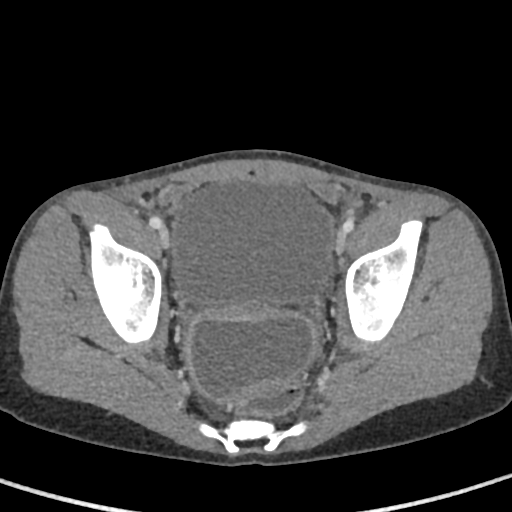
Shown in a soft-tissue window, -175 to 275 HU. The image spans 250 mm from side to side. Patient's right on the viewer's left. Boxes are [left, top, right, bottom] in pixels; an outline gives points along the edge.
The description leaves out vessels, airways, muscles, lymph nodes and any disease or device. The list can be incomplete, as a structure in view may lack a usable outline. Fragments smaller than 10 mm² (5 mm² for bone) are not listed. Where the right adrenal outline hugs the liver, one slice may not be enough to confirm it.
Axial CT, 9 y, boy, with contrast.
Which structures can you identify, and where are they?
The small intestine is at outline 184,183 192,186 192,189 187,194 168,204 162,205 160,203 158,199 169,187. Urinary bladder: outline 224,181 294,184 326,209 333,229 332,271 329,286 319,299 295,306 198,308 190,306 181,296 173,271 176,215 182,203 196,190. Large intestine: outline 220,309 290,310 303,314 315,329 315,350 310,363 293,378 259,383 227,403 205,397 197,390 190,374 186,338 196,315. Rectum at [233, 382, 303, 417]. Bones: outline 96,224 105,226 115,242 147,256 157,267 161,279 160,302 155,328 146,340 134,343 126,341 104,313 91,268 90,233; outline 242,420 261,421 271,424 274,433 285,432 300,423 302,423 305,428 297,435 289,435 282,438 272,450 267,450 264,448 270,441 266,435 254,438 234,439 233,444 238,449 236,452 229,452 221,440 205,435 200,429 200,426 205,424 213,428 221,437 226,440 228,435 225,430 229,428 233,422; outline 412,220 421,222 421,229 414,268 401,309 381,339 362,339 354,332 349,316 345,291 347,271 360,257 394,242 402,224. Skin surface: outline 243,149 287,151 376,176 430,186 451,194 468,206 493,242 510,294 510,406 453,431 396,447 294,467 228,469 107,448 51,433 1,413 1,269 30,215 50,197 72,186 205,154.